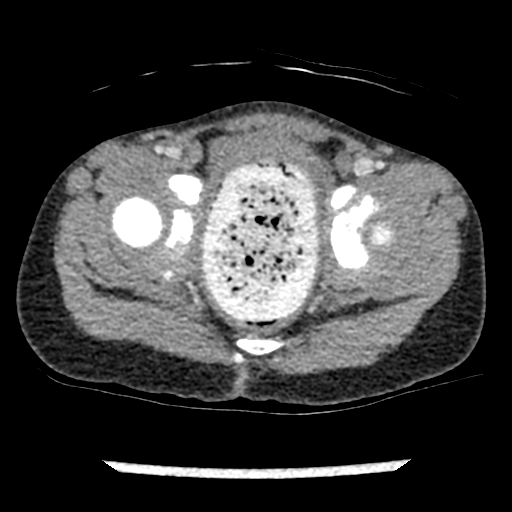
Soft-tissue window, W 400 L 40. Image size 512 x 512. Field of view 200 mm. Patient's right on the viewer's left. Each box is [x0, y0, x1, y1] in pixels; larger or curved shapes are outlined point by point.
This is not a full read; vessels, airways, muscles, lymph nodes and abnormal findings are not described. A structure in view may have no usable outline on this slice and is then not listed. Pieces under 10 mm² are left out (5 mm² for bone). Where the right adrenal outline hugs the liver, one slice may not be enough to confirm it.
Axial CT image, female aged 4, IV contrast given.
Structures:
| Organ or tissue | Where |
|---|---|
| Urinary bladder | outline 253,131 278,131 296,138 311,147 323,158 327,167 326,172 321,175 297,159 272,153 252,155 219,171 210,170 208,166 208,145 211,140; about 4.5 cm² on this slice |
| Rectum | outline 261,155 288,158 307,168 319,188 321,212 321,261 313,293 292,321 269,331 240,327 223,318 206,297 198,272 200,231 216,180 235,164; about 27.6 cm² on this slice |
| Right femoral head | [113, 197, 160, 246]; about 2.9 cm² on this slice |
| Left femoral head | [371, 222, 393, 245] |
| Other bones | [167, 210, 193, 246]; [169, 174, 201, 204]; [239, 339, 278, 353]; [330, 186, 375, 268] |
| Outer skin contour | outline 250,101 287,102 321,112 435,161 461,184 473,203 481,226 486,304 477,341 460,364 442,375 392,393 335,405 306,407 245,401 203,402 86,382 58,373 37,356 20,325 16,304 17,280 37,213 58,176 83,153 110,138 |